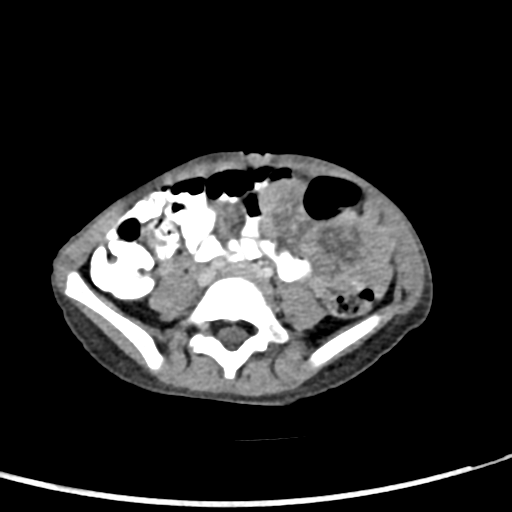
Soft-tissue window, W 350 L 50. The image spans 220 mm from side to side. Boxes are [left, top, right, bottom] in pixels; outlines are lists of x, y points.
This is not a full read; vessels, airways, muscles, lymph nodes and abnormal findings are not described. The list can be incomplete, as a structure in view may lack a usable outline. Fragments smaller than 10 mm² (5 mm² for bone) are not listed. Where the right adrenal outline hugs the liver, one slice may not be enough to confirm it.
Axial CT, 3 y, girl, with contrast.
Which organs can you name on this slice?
Small intestine and large intestine.
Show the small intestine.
At [104, 228, 115, 239]; outline 248,164 286,165 303,179 320,173 342,176 372,200 380,220 394,237 390,258 393,272 384,295 378,298 374,287 363,285 320,298 303,283 282,280 274,264 264,257 237,263 215,258 192,263 163,277 154,276 155,259 142,243 144,224 137,215 126,214 132,205 153,190 180,178.
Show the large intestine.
Outline 129,215 141,221 142,235 139,242 153,259 149,274 154,284 151,290 141,297 118,299 94,284 89,268 93,252 103,242 117,238 116,224 121,218; [326, 287, 375, 318].
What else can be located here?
- Bones: outline 72,272 75,272 79,276 88,289 100,301 141,328 152,339 155,348 162,357 162,361 158,368 151,368 135,345 112,323 65,292 68,275; outline 238,277 252,283 261,293 265,304 287,334 287,338 284,341 270,340 265,349 254,350 236,369 233,377 227,378 224,368 213,357 193,350 190,345 191,339 198,334 212,337 228,351 235,351 257,334 259,329 251,322 240,318 219,318 200,323 190,318 212,285 220,280; outline 373,316 377,316 378,320 377,323 368,332 322,363 318,365 315,365 313,363 311,360 312,355 318,349 345,331
- Skin surface: outline 216,152 306,155 351,175 359,175 383,192 410,221 429,263 432,297 422,322 353,379 309,399 285,405 250,405 158,394 130,386 108,373 79,343 58,307 51,284 54,260 76,232 134,188 194,158